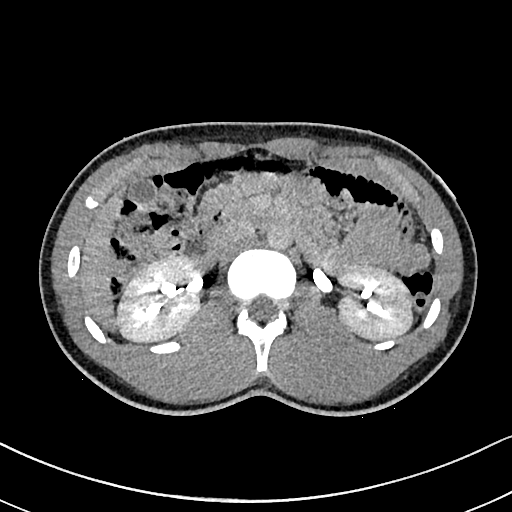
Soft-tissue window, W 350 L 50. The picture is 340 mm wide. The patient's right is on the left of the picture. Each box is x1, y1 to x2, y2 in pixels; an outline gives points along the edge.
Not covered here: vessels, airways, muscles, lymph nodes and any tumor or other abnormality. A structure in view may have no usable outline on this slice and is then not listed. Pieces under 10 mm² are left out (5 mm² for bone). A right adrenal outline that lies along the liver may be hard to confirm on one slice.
Pediatric CT, axial slice, 15-year-old male, with contrast.
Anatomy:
[{"structure": "liver", "location": ["outline [122, 187, 125, 188, 125, 191, 118, 203, 107, 242, 106, 286, 115, 324, 115, 330, 111, 331, 96, 322, 87, 309, 81, 288, 80, 264, 92, 224, 113, 195]"]},
{"structure": "large intestine", "location": ["outline [238, 155, 277, 159, 286, 163, 291, 171, 247, 170, 233, 175, 222, 174, 218, 182, 205, 183, 196, 195, 181, 252, 139, 269, 124, 286, 114, 308, 108, 288, 110, 237, 135, 226, 150, 210, 169, 212, 172, 209, 175, 194, 163, 179, 165, 173, 199, 160]", "outline [418, 270, 429, 271, 432, 272, 434, 275, 434, 283, 431, 295, 423, 311, 420, 314, 413, 309, 412, 293, 401, 279, 401, 277, 404, 274]"]},
{"structure": "small intestine", "location": ["outline [125, 195, 135, 204, 144, 209, 145, 214, 136, 223, 123, 229, 114, 231, 113, 228, 118, 208]", "outline [157, 173, 161, 174, 162, 181, 171, 190, 173, 194, 172, 204, 168, 210, 155, 208, 153, 206, 158, 198, 158, 193, 151, 180, 151, 177]", "outline [316, 164, 359, 172, 399, 195, 411, 214, 413, 238, 424, 244, 429, 253, 429, 266, 399, 274, 392, 269, 367, 264, 331, 275, 304, 258, 298, 239, 287, 227, 253, 227, 252, 211, 265, 210, 271, 205, 274, 196, 270, 192, 232, 199, 193, 222, 204, 193, 219, 184, 230, 184, 234, 177, 246, 172, 287, 175]"]},
{"structure": "right kidney", "location": ["outline [170, 257, 189, 259, 195, 266, 196, 274, 186, 283, 163, 283, 160, 287, 161, 293, 168, 298, 194, 294, 199, 299, 199, 305, 184, 326, 171, 337, 157, 342, 132, 341, 126, 338, 118, 327, 117, 310, 122, 294, 130, 280, 141, 270]"]},
{"structure": "gallbladder", "location": ["outline [139, 179, 145, 179, 149, 181, 155, 189, 155, 199, 151, 204, 147, 206, 140, 205, 128, 195, 128, 188, 130, 184]"]},
{"structure": "duodenum", "location": ["outline [221, 207, 227, 210, 228, 216, 227, 219, 215, 231, 212, 244, 207, 256, 203, 260, 197, 260, 186, 255, 183, 248, 188, 235, 208, 214]", "outline [266, 194, 269, 194, 272, 198, 271, 202, 266, 207, 262, 209, 254, 209, 251, 207, 249, 203, 250, 198]"]},
{"structure": "pancreas", "location": ["outline [236, 200, 244, 200, 249, 206, 250, 216, 249, 219, 244, 223, 237, 223, 230, 214, 230, 204]"]},
{"structure": "spinal canal", "location": ["outline [258, 300, 265, 300, 272, 305, 273, 314, 270, 318, 266, 320, 259, 320, 252, 314, 251, 308, 253, 304]"]},
{"structure": "left kidney", "location": ["outline [364, 267, 385, 270, 409, 292, 412, 323, 404, 333, 388, 339, 371, 340, 353, 333, 340, 321, 339, 303, 346, 295, 358, 301, 366, 311, 386, 319, 388, 317, 385, 308, 372, 297, 373, 291, 369, 286, 351, 288, 339, 282, 342, 274]"]},
{"structure": "bones", "location": ["outline [75, 246, 78, 248, 79, 251, 79, 266, 77, 271, 71, 277, 68, 274, 67, 263, 69, 253]", "outline [87, 316, 101, 330, 105, 338, 105, 341, 103, 343, 98, 341, 87, 328, 85, 324, 85, 318]", "x1=86 y1=197 x2=97 y2=208", "outline [168, 342, 175, 342, 179, 345, 179, 348, 173, 352, 159, 354, 153, 352, 150, 349, 154, 346]", "outline [254, 249, 276, 251, 289, 260, 295, 271, 295, 283, 292, 292, 288, 296, 275, 299, 265, 293, 259, 293, 249, 300, 244, 300, 232, 292, 228, 283, 230, 266, 242, 252]", "outline [243, 309, 247, 311, 246, 318, 262, 329, 270, 322, 277, 319, 280, 311, 285, 316, 286, 324, 283, 331, 278, 334, 270, 344, 267, 357, 267, 367, 264, 371, 257, 370, 257, 357, 254, 344, 251, 339, 248, 336, 238, 332, 237, 320, 240, 312]", "x1=375 y1=340 x2=394 y2=349", "outline [435, 299, 439, 300, 439, 312, 434, 321, 428, 327, 424, 327, 424, 321]", "outline [434, 229, 438, 230, 442, 236, 442, 250, 440, 253, 438, 253, 435, 250, 432, 243, 431, 232]"]},
{"structure": "skin surface", "location": ["outline [195, 122, 316, 122, 368, 130, 405, 146, 442, 179, 454, 195, 473, 237, 477, 285, 471, 315, 461, 339, 424, 383, 387, 407, 359, 415, 321, 415, 263, 396, 250, 397, 206, 413, 168, 415, 121, 401, 94, 383, 66, 356, 48, 324, 38, 281, 40, 250, 54, 209, 77, 174, 115, 142, 145, 130]"]}]